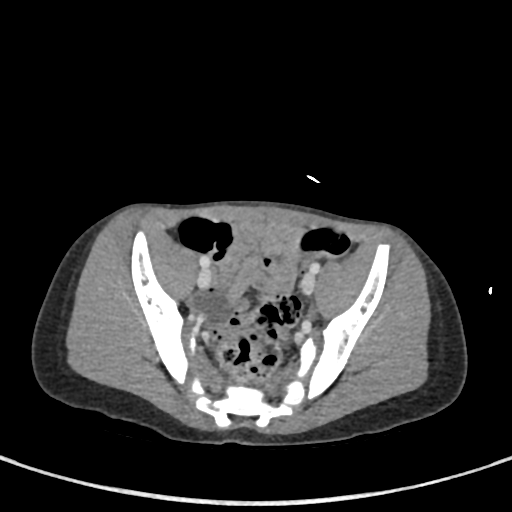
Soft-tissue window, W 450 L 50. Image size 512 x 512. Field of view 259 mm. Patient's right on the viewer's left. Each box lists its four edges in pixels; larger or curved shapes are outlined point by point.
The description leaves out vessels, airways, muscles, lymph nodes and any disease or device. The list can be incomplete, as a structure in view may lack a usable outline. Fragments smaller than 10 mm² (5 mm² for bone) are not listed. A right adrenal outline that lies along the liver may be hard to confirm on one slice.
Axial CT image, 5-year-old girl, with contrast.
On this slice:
Small intestine: outline (207, 216) (230, 220) (272, 219) (295, 226) (335, 229) (328, 245) (305, 254) (297, 268) (292, 291) (271, 292) (261, 299) (253, 287) (245, 291) (247, 316) (263, 336) (260, 341) (254, 341) (243, 331) (235, 331) (212, 349) (208, 331) (203, 326) (203, 314) (188, 304) (193, 293) (210, 283) (211, 259) (206, 254) (181, 246) (176, 234) (196, 228). Large intestine at left=176, top=215, right=201, bottom=231; outline (280, 292) (295, 292) (304, 303) (303, 314) (293, 326) (290, 338) (279, 344) (282, 352) (270, 350) (262, 353) (238, 368) (231, 378) (218, 364) (215, 357) (216, 349) (224, 340) (238, 332) (247, 335) (255, 343) (261, 342) (264, 335) (252, 323) (249, 314) (266, 296); outline (339, 231) (347, 232) (351, 236) (352, 244) (349, 250) (343, 256) (338, 258) (318, 257) (314, 259) (307, 266) (305, 273) (301, 277) (299, 277) (300, 265) (306, 255) (311, 251) (326, 248) (333, 241) (335, 234). Rectum at outline (270, 352) (278, 352) (282, 355) (283, 358) (275, 371) (264, 383) (256, 386) (250, 386) (244, 385) (236, 381) (235, 376) (239, 370) (247, 366) (260, 356). Skeleton at outline (138, 233) (142, 233) (145, 237) (153, 273) (159, 285) (174, 301) (182, 319) (180, 340) (187, 361) (182, 382) (170, 373) (160, 357) (134, 288) (132, 249); outline (195, 381) (199, 383) (202, 389) (201, 394) (209, 401) (211, 408) (215, 402) (223, 400) (227, 396) (230, 387) (244, 387) (256, 390) (260, 392) (262, 401) (274, 408) (279, 407) (284, 402) (288, 387) (293, 382) (299, 382) (302, 385) (304, 395) (298, 403) (291, 406) (289, 414) (272, 417) (264, 426) (258, 425) (259, 417) (255, 414) (242, 415) (236, 413) (229, 413) (227, 415) (228, 424) (220, 426) (211, 414) (197, 407) (196, 402) (199, 395) (192, 388); left=299, top=339, right=315, bottom=375; outline (382, 244) (385, 244) (389, 250) (385, 282) (379, 301) (337, 376) (324, 390) (310, 397) (308, 395) (310, 381) (324, 348) (324, 331) (334, 318) (347, 310) (357, 299) (370, 272) (376, 251). The outer skin contour is at outline (227, 200) (262, 200) (309, 206) (340, 216) (389, 224) (411, 237) (444, 276) (461, 318) (467, 369) (456, 398) (433, 415) (387, 431) (312, 447) (256, 449) (175, 441) (129, 423) (70, 406) (48, 394) (34, 373) (32, 337) (54, 273) (77, 238) (103, 217) (132, 204) (199, 204).